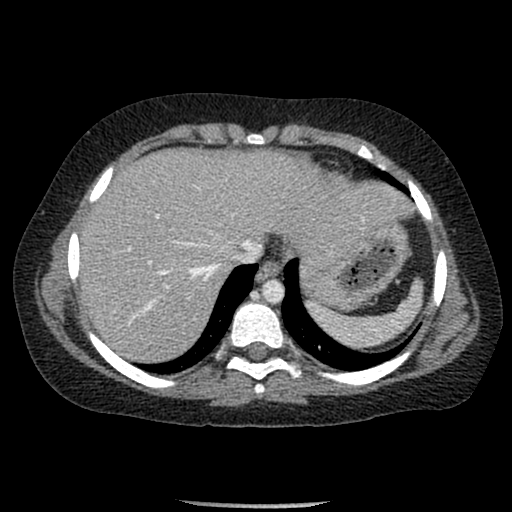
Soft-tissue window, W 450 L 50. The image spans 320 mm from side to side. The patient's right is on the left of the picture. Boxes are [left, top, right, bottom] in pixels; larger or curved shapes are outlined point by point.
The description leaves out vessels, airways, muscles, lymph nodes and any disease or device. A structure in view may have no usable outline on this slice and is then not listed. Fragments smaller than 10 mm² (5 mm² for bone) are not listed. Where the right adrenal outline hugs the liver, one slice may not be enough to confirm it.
Axial CT, 11-year-old male, IV contrast given.
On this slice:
- Spinal canal: outline 253,344 262,344 265,346 267,349 267,355 263,359 256,360 252,359 249,356 247,350 248,347
- Right lung: outline 244,265 253,267 251,288 235,306 229,324 223,334 216,343 195,362 181,363 176,367 172,364 192,349 204,333 226,281 235,268
- Left lung: outline 290,261 295,261 297,264 297,290 301,305 312,322 326,336 340,346 359,354 373,355 385,352 393,352 393,354 386,359 381,359 362,368 343,369 324,362 303,347 288,330 282,316 282,303 286,296 284,269
- Esophagus: [262, 262, 279, 276]
- Liver: outline 180,147 288,152 356,179 389,184 409,198 413,213 380,225 330,269 303,279 299,276 298,256 281,237 270,232 263,240 259,259 239,263 229,271 201,333 187,350 165,361 136,361 111,348 96,333 83,309 78,289 82,239 92,210 121,172 144,156
- Spleen: outline 417,276 421,278 424,287 423,303 417,315 403,331 377,345 350,348 341,344 317,324 304,305 304,301 309,298 349,316 388,314 409,293 412,282
- Stomach: outline 395,221 403,227 407,236 407,255 393,279 375,295 355,307 338,309 304,292 302,281 325,275 364,239
- Bones: outline 73,234 76,235 78,240 79,262 77,274 74,277 71,277 68,271 68,247 70,238; outline 110,168 112,171 111,177 106,188 97,198 93,200 90,199 90,194 99,179; outline 92,335 125,362 150,376 172,383 166,387 151,387 140,383 123,374 109,363 97,350 90,338 90,336; outline 234,358 239,358 250,364 264,364 272,360 280,359 288,365 293,363 297,364 301,371 301,375 299,377 292,377 286,369 278,368 269,371 263,377 257,379 244,371 228,367 230,361; outline 248,304 260,304 273,312 277,319 282,337 281,344 278,347 272,347 263,341 251,341 245,345 235,345 233,343 231,335 235,316 243,306; [248, 134, 263, 143]; [255, 384, 263, 392]; outline 404,354 407,355 398,366 390,372 368,383 349,384 337,381 325,375 339,375 367,370 394,360; [358, 146, 371, 158]; outline 409,182 411,182 419,190 426,201 431,214 430,218 427,218 423,215 417,207 415,200 411,194; outline 441,252 443,253 446,262 446,282 441,300 439,303 437,303 434,298 435,268 438,256
- Skin surface: outline 186,92 365,100 402,114 437,143 457,171 471,201 493,260 501,294 502,318 497,339 477,383 463,401 446,409 404,411 364,421 318,427 192,426 92,411 67,400 46,382 26,347 14,301 12,275 22,235 64,158 90,127 133,102